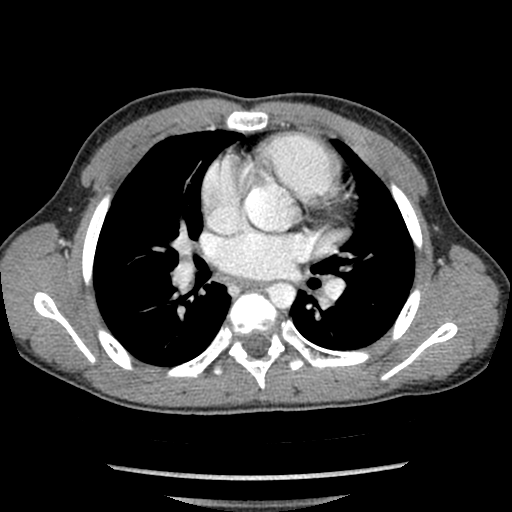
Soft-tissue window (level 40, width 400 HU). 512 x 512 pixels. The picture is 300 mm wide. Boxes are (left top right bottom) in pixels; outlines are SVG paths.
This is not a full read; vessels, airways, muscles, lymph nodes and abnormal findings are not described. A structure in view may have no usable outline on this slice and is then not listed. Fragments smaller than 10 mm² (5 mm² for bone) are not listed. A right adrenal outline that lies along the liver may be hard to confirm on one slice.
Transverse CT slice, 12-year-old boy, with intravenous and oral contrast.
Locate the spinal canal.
Outline M252 332H261L267 337V348L260 355H251L246 349V340Z.
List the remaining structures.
- Right lung: outline M217 130L234 132L238 137L216 154L201 178V230L192 237L180 212L177 234L166 244L150 245L149 249L162 254L172 250L177 254V262L168 272L174 291L163 305H174L180 322L186 320L185 303L191 306L197 297L205 296L207 284L214 282L223 286L229 304L219 328L199 353L173 365H157L133 354L113 333L102 315L94 286L98 240L114 197L152 148L173 136Z with a hole M200 160L202 162L183 194V181Z
- Left lung: outline M337 143L345 145L387 189L401 215L413 249V279L399 312L380 336L359 347H328L311 341L297 328L291 311L295 304L301 303L319 322L321 312L337 305L348 285L341 275L319 273L314 266L328 259L340 258L344 261L337 271L342 274L352 270L357 261L358 255L345 250L344 246L360 220L362 199L352 168L338 150Z
- Heart: outline M281 130L318 134L343 158L358 197L355 228L339 249L292 279L283 282L239 279L213 267L200 247L203 180L214 160L228 146Z
- Esophagus: (239 281 262 289)
- Bones: outline M38 292L46 294L53 301L59 313L69 324L93 356V362L90 361L78 347L69 332L62 324L53 318L43 316L36 310L33 301L35 295Z; outline M105 198H107L108 200L107 208L97 236L90 276L89 279L86 281L82 270V253L85 236L96 208Z; outline M100 331L109 334L123 348L129 358L130 369L122 367L108 355L101 344L99 338Z; outline M228 330L230 331L231 336L226 346L195 376H173L169 374V372L172 369L189 362L206 350L214 347L223 339Z; outline M234 112H261L266 115L267 122L263 127L258 129L241 130L234 127H230L228 125V118Z; outline M274 335L277 336L284 348L267 368L264 374V386L261 387L256 378L241 363L237 361L236 358L229 353V351L232 346L236 342H238L246 353V359L248 361L266 362L271 359L268 350L272 344L271 341Z; outline M253 293L262 296L271 305L275 313V324L268 331H263L258 328H253L246 333L235 331L234 324L231 319V310L240 297Z; outline M287 321L292 324L296 333L316 346L327 350L340 352H361L366 354L367 358L362 362L352 365L324 367L315 366L282 335V324Z; (290 360 302 369); outline M448 322L454 324L457 328L456 332L449 339L429 345L406 366L387 378L382 379V377L385 374L406 360L434 332L442 325Z; outline M393 186L400 190L406 197L418 220L421 232V244L419 246L413 239L406 225V222L393 194Z; outline M415 291L419 292V303L416 312L407 329L398 338L394 339L393 332L396 321L409 297Z
- Skin surface: outline M184 87L209 88L246 97L289 92L336 96L372 108L405 129L426 153L454 219L510 280V298L495 344L482 370L466 382L445 391L367 405L305 411L179 415L143 411L106 401L30 363L16 344L1 300V240L51 198L85 140L107 117L142 96Z